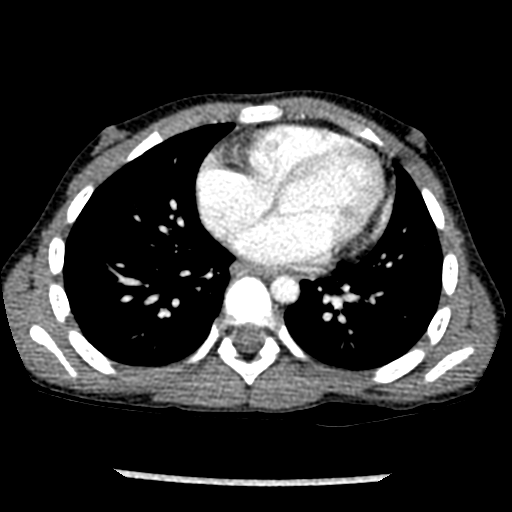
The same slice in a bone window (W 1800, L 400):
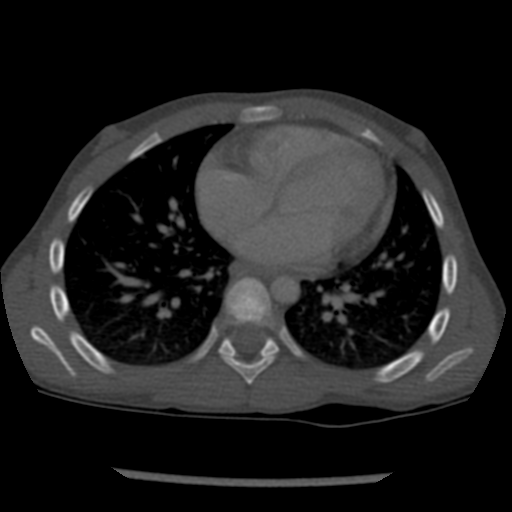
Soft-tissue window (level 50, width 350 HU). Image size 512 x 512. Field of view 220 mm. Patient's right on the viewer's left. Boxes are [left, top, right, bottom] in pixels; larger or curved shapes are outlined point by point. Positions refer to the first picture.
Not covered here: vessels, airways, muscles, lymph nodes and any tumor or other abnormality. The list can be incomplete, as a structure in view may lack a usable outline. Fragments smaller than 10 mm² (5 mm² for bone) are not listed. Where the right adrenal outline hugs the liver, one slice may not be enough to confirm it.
Transverse CT slice, female, 4 years old, with intravenous and oral contrast.
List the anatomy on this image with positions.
Right lung: outline 213,124 230,124 232,127 203,157 195,174 193,189 199,222 232,257 219,310 205,338 186,355 155,364 118,361 103,353 87,338 70,306 64,260 72,228 94,192 128,163 174,136 with a hole 172,197 178,203 177,212 184,218 183,228 168,218 168,201 with a hole 161,223 172,228 168,236 158,230 with a hole 117,261 125,264 124,274 149,285 127,287 117,283 106,268 107,263 with a hole 154,292 161,294 160,301 145,306 143,299 with a hole 173,297 180,299 180,305 172,310 169,318 159,319 156,316 158,308 168,305. Heart at outline 264,125 301,125 335,130 359,138 375,151 387,174 389,203 385,221 373,239 325,269 297,272 240,257 209,233 202,223 196,201 196,180 202,164 228,138 248,128. Vertebral canal: [235, 327, 263, 352]. The esophagus is at [243, 265, 269, 278]. Left lung: outline 398,167 408,175 419,193 439,244 441,280 435,310 424,331 397,357 370,367 329,363 307,351 294,338 284,316 301,297 303,281 315,282 337,276 357,265 376,247 394,210 with a hole 383,251 394,260 393,267 388,270 374,265 with a hole 344,281 363,296 378,289 385,293 373,306 363,301 347,304 344,312 348,322 344,326 334,320 324,322 320,315 325,308 316,287 321,285 325,291 332,291. Bone: outline 35,325 39,326 44,330 51,338 57,348 62,353 66,361 75,372 76,374 74,376 70,374 58,357 51,350 32,338 30,335 30,330; [48, 238, 63, 273]; [49, 285, 69, 321]; [67, 186, 92, 221]; outline 72,332 77,332 80,334 104,357 112,370 110,373 104,373 96,369 76,351 70,342 69,338; [128, 132, 161, 159]; outline 213,326 215,326 217,330 218,334 216,338 202,357 196,360 193,359 208,339; outline 226,338 230,340 235,350 236,354 234,358 246,364 256,362 262,357 260,351 264,346 266,339 268,338 274,341 278,347 278,351 274,354 275,356 272,362 259,372 251,383 248,383 240,373 222,358 218,351 223,340; [225, 278, 270, 324]; [241, 105, 280, 122]; [279, 326, 302, 356]; [360, 128, 381, 144]; outline 414,350 420,351 423,355 420,361 410,370 388,382 380,382 376,380 378,372 383,367; [422, 189, 444, 227]; outline 468,347 472,348 473,350 464,359 454,364 450,368 446,369 433,380 429,381 426,379 426,374 446,356 453,352; [428, 308, 450, 343]; [442, 255, 457, 293]. The body surface (skin) is at outline 282,90 328,91 365,102 412,126 439,156 503,307 492,352 472,388 452,401 404,410 331,404 288,413 208,413 87,403 51,391 37,382 21,357 1,305 4,300 0,268 37,220 76,156 106,128 174,100 209,93.